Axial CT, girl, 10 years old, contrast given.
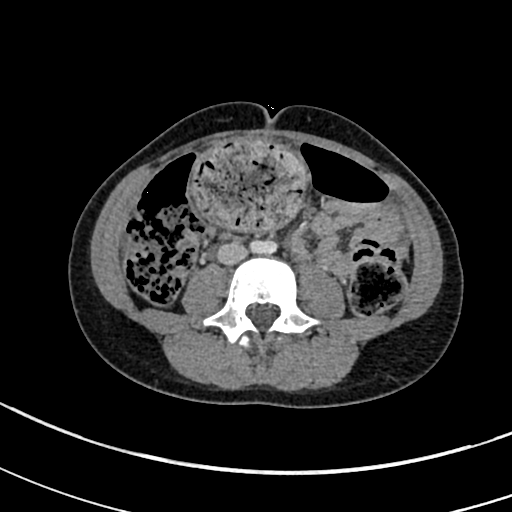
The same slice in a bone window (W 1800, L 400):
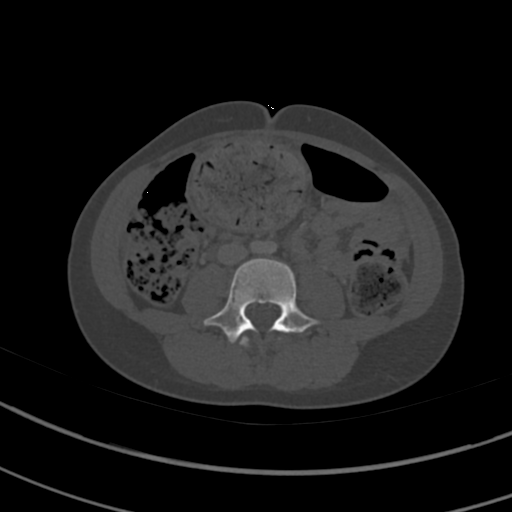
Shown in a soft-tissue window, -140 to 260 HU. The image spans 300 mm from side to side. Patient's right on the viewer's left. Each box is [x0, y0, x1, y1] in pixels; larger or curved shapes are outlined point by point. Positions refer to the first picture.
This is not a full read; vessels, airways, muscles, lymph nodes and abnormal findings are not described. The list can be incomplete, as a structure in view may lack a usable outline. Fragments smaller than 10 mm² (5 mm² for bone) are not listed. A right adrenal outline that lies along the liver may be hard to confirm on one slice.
Anatomy:
Large intestine: outline 231,135 302,140 335,150 376,171 389,184 391,192 378,203 351,203 310,189 297,215 282,229 264,235 231,234 211,226 175,301 168,307 154,306 132,289 122,272 119,246 126,214 139,189 157,168 177,156; outline 365,258 383,260 399,268 405,275 408,289 403,298 393,307 372,316 360,317 353,314 349,308 347,286 352,267 356,262
Small intestine: outline 391,196 397,201 406,227 406,259 401,266 380,257 367,256 355,261 347,278 342,280 316,264 296,261 290,256 288,235 300,223 314,218 324,199 371,205 380,204 with a hole 361,222 364,226 353,231 349,250 342,252 337,247 340,238 337,231 with a hole 307,229 311,229 317,237 316,247 312,251 305,248 307,239 301,235
Bones: outline 255,258 275,260 289,267 295,281 295,304 302,313 317,323 302,332 270,330 281,313 280,307 268,301 255,301 249,303 244,312 256,331 248,329 233,342 220,326 204,324 205,319 225,306 235,271 243,263; [240, 336, 247, 345]
Skin surface: outline 235,101 252,102 270,110 314,106 351,120 390,150 426,186 445,212 455,232 463,273 461,312 443,355 412,384 378,399 337,407 298,409 200,403 165,395 128,379 102,359 84,336 70,298 68,258 74,229 86,204 117,168 170,126 208,106